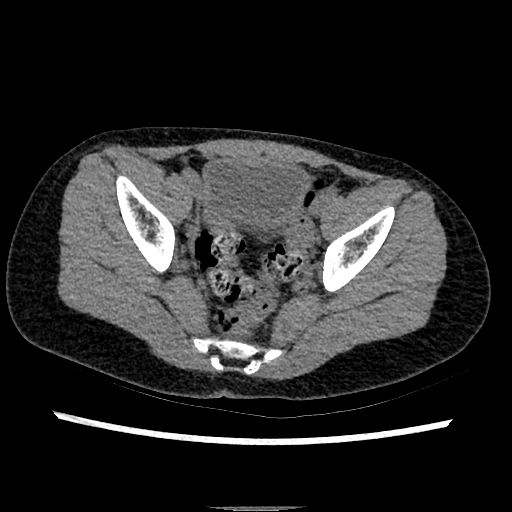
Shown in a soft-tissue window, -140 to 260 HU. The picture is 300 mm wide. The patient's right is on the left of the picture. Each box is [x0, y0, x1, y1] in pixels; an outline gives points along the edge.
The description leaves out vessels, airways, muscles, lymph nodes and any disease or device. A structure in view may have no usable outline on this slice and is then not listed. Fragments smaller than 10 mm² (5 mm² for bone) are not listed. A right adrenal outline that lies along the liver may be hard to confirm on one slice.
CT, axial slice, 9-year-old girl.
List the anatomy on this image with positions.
- Large bowel: outline 317,174 325,175 327,180 309,208 304,242 306,260 299,274 280,283 277,296 265,295 239,303 223,301 200,271 194,257 192,245 198,231 213,225 234,226 247,242 247,249 240,256 239,263 247,275 257,278 260,256 285,236
- Bladder: outline 231,157 272,160 304,169 308,182 294,214 282,224 269,229 207,221 204,216 203,167 212,160
- Rectum: [214, 297, 276, 335]
- Bone: outline 120,176 127,178 168,220 173,228 174,248 172,258 163,271 157,270 148,262 125,226 116,190 116,181; outline 195,339 217,339 222,342 233,341 243,343 249,346 263,346 272,350 279,350 281,353 273,359 263,363 254,372 247,373 244,369 251,363 250,362 241,357 229,357 222,351 220,347 211,343 207,345 206,351 201,351 196,347 194,343; [211, 357, 222, 369]; outline 387,207 393,208 394,216 379,249 348,282 333,291 326,289 322,276 328,246
- Body surface (skin): outline 144,126 235,128 291,134 386,156 411,166 448,195 465,215 477,237 490,281 489,307 482,325 457,354 409,379 358,393 305,401 277,398 199,400 165,395 109,377 35,347 14,324 5,289 8,253 26,202 45,172 73,147 103,132